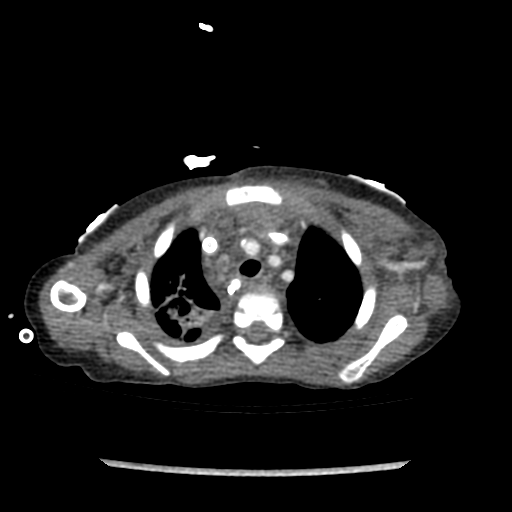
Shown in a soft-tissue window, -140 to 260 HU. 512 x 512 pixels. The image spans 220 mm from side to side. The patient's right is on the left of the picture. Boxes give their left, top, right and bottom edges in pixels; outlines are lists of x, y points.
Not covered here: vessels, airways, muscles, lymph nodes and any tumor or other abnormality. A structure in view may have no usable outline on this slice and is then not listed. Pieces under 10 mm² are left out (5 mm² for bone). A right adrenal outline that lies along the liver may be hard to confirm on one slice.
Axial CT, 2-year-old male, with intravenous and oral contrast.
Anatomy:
Spinal canal: left=247, top=322, right=268, bottom=343
Right lung: outline (189, 230) (192, 230) (197, 236) (201, 276) (217, 299) (218, 305) (215, 308) (199, 305) (192, 293) (188, 292) (186, 285) (187, 270) (176, 273) (173, 280) (167, 279) (168, 284) (173, 284) (173, 288) (165, 293) (157, 304) (152, 299) (152, 278) (155, 268) (178, 237); left=180, top=301, right=188, bottom=312
Left lung: outline (310, 228) (322, 232) (344, 252) (355, 268) (361, 286) (361, 300) (350, 325) (340, 335) (327, 341) (316, 341) (306, 336) (288, 309) (287, 291) (296, 276) (300, 243)
Thymus: left=235, top=205, right=284, bottom=230
Esophagus: left=226, top=275, right=242, bottom=296
Skeleton: left=50, top=280, right=86, bottom=312; outline (120, 332) (130, 333) (144, 351) (161, 365) (168, 373) (162, 373) (139, 352) (121, 345) (117, 340) (117, 336); left=136, top=272, right=148, bottom=304; left=154, top=227, right=173, bottom=256; outline (216, 336) (220, 337) (219, 341) (213, 350) (208, 354) (200, 358) (192, 360) (189, 359) (181, 362) (167, 356) (157, 346) (158, 344) (174, 348) (194, 346) (201, 344); left=226, top=186, right=281, bottom=205; outline (236, 336) (241, 337) (247, 344) (255, 346) (269, 344) (277, 338) (281, 339) (283, 343) (262, 361) (256, 363) (234, 343) (233, 340); left=234, top=294, right=281, bottom=330; outline (396, 315) (400, 315) (405, 318) (407, 325) (404, 330) (379, 350) (370, 363) (365, 367) (359, 377) (350, 381) (344, 380) (340, 376) (340, 374) (348, 365) (358, 360) (369, 352) (378, 340) (385, 325) (391, 318); left=342, top=233, right=361, bottom=264; left=356, top=289, right=375, bottom=327
Outer skin contour: outline (250, 166) (295, 166) (349, 174) (366, 178) (394, 192) (437, 233) (443, 244) (459, 298) (457, 316) (449, 330) (428, 351) (390, 377) (353, 391) (318, 391) (254, 382) (205, 389) (114, 385) (91, 379) (79, 367) (55, 363) (37, 347) (34, 330) (24, 316) (24, 300) (30, 281) (47, 262) (63, 254) (71, 254) (80, 238) (102, 220) (107, 210) (173, 180) (217, 180) (228, 172)